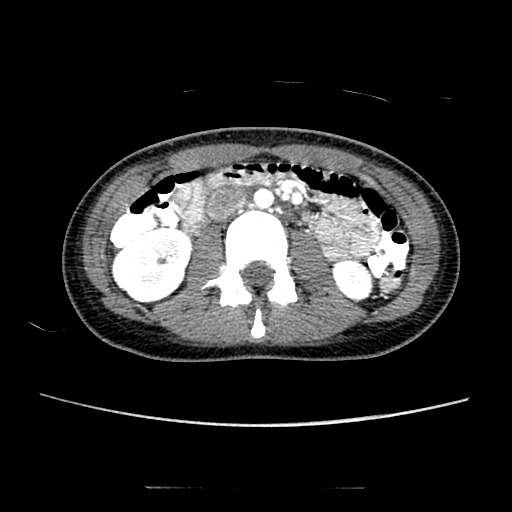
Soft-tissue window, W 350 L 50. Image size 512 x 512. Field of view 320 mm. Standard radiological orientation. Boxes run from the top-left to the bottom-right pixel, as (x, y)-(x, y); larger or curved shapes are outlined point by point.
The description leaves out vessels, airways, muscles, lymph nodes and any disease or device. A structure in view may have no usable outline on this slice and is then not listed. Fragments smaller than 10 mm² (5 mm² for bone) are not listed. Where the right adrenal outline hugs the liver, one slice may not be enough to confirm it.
Axial CT image, girl, 15 years old, with intravenous and oral contrast.
Outlined structures:
[{"structure": "duodenum", "location": ["outline (226, 171) (235, 171) (255, 177) (265, 177) (274, 175) (281, 176) (268, 186) (222, 185) (210, 194) (205, 193) (208, 181) (214, 176)"]},
{"structure": "small bowel", "location": ["outline (272, 162) (326, 168) (355, 179) (359, 184) (357, 198) (380, 230) (371, 252) (362, 259) (327, 259) (315, 233) (303, 219) (322, 214) (319, 201) (300, 180) (281, 172) (253, 174) (228, 167) (216, 171) (202, 188) (205, 205) (198, 233) (191, 237) (180, 226) (181, 215) (172, 204) (171, 197) (181, 187) (198, 182) (208, 172) (222, 166)"]},
{"structure": "large bowel", "location": ["outline (191, 169) (200, 169) (202, 171) (201, 176) (196, 181) (178, 187) (169, 197) (169, 203) (177, 214) (178, 220) (174, 223) (148, 228) (115, 247) (110, 240) (109, 233) (128, 204) (159, 179)", "outline (363, 183) (379, 191) (394, 208) (399, 216) (401, 229) (409, 241) (410, 250) (407, 263) (397, 289) (391, 295) (379, 292) (378, 280) (367, 262) (382, 237) (382, 230) (377, 219) (360, 196) (360, 187)"]},
{"structure": "right kidney", "location": ["outline (155, 228) (173, 228) (185, 233) (190, 240) (191, 251) (183, 278) (173, 291) (154, 301) (137, 301) (115, 282) (112, 263) (130, 241)"]},
{"structure": "left kidney", "location": ["outline (341, 260) (350, 260) (357, 262) (367, 269) (371, 278) (371, 291) (368, 296) (358, 300) (352, 299) (348, 297) (339, 288) (333, 276) (333, 267) (337, 261)"]},
{"structure": "bone", "location": ["outline (253, 211) (271, 216) (283, 230) (287, 243) (287, 269) (297, 297) (292, 302) (282, 305) (269, 298) (268, 293) (274, 285) (275, 271) (262, 259) (249, 261) (239, 271) (243, 285) (251, 296) (247, 303) (222, 305) (220, 288) (216, 284) (207, 284) (221, 274) (221, 268) (226, 262) (228, 227) (242, 214)", "(252, 311)-(265, 337)"]},
{"structure": "body surface (skin)", "location": ["outline (233, 126) (304, 128) (352, 138) (397, 158) (431, 186) (445, 204) (455, 226) (459, 273) (449, 302) (429, 327) (404, 346) (366, 359) (238, 359) (178, 363) (149, 359) (118, 349) (100, 339) (84, 324) (66, 291) (62, 248) (72, 214) (89, 188) (116, 162) (141, 148) (184, 134)"]}]